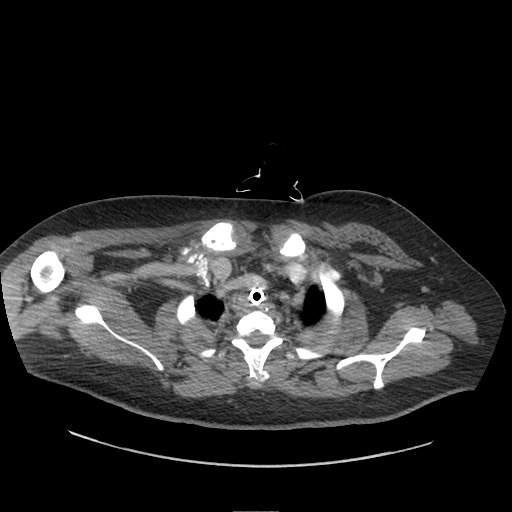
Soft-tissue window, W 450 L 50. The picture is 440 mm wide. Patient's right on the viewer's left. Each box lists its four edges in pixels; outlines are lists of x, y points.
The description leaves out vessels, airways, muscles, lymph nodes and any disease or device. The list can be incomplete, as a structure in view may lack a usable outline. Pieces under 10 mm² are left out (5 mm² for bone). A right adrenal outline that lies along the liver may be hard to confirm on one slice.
Transverse CT slice, 15-year-old boy, IV and oral contrast given.
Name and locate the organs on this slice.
- Right lung: outline (204, 296) (212, 296) (220, 302) (222, 309) (217, 317) (211, 318) (200, 313) (198, 309) (198, 302)
- Spinal canal: outline (257, 332) (263, 334) (266, 339) (262, 345) (254, 347) (248, 343) (247, 336)
- Esophagus: outline (264, 302) (274, 303) (276, 306) (275, 310) (272, 313) (262, 311) (259, 308) (259, 306) (261, 303)
- Left lung: outline (311, 286) (316, 286) (323, 295) (325, 301) (325, 311) (316, 322) (308, 325) (304, 323) (300, 315) (306, 294)
- Bones: outline (46, 251) (52, 251) (56, 254) (58, 260) (64, 269) (64, 274) (60, 282) (52, 290) (43, 292) (35, 285) (30, 273) (31, 267) (36, 258); outline (83, 305) (92, 305) (96, 307) (104, 323) (112, 332) (128, 342) (136, 344) (149, 352) (159, 361) (162, 368) (159, 369) (154, 361) (139, 347) (119, 339) (101, 324) (97, 322) (87, 324) (82, 323) (81, 320) (75, 314) (75, 311) (77, 308); outline (189, 296) (193, 298) (194, 314) (192, 317) (182, 323) (177, 317) (177, 310) (180, 304); outline (220, 222) (231, 225) (232, 230) (230, 235) (232, 241) (235, 243) (235, 246) (232, 249) (214, 250) (208, 247) (202, 240) (203, 235) (214, 225); left=202, top=349, right=214, bottom=356; outline (254, 311) (260, 311) (269, 316) (275, 326) (273, 334) (282, 339) (280, 344) (270, 350) (265, 359) (262, 369) (268, 374) (268, 377) (264, 379) (262, 379) (264, 376) (259, 373) (257, 374) (256, 378) (253, 376) (250, 377) (248, 372) (249, 367) (243, 352) (232, 343) (232, 340) (240, 338) (244, 340) (251, 348) (260, 349) (271, 339) (269, 334) (263, 333) (259, 329) (254, 329) (249, 334) (240, 335) (236, 326) (243, 316); outline (294, 233) (298, 234) (303, 241) (305, 246) (304, 250) (301, 255) (286, 256) (281, 253) (280, 250) (289, 237); outline (297, 348) (309, 350) (318, 355) (316, 357) (311, 358) (302, 358) (298, 355) (296, 350); outline (326, 279) (335, 285) (341, 292) (343, 297) (343, 308) (341, 312) (337, 315) (328, 307) (326, 302) (326, 297) (322, 286) (322, 282); outline (413, 327) (423, 329) (425, 331) (424, 336) (420, 342) (407, 343) (384, 364) (381, 372) (381, 381) (383, 384) (382, 386) (377, 388) (374, 386) (377, 371) (375, 365) (370, 361) (359, 360) (354, 361) (340, 368) (337, 367) (337, 365) (342, 360) (349, 357) (360, 354) (377, 355) (393, 351) (404, 338) (404, 336) (410, 328)
- Skin surface: outline (330, 190) (360, 190) (397, 202) (425, 223) (495, 289) (503, 304) (503, 318) (491, 355) (471, 389) (380, 423) (303, 426) (281, 431) (219, 429) (140, 415) (87, 393) (41, 379) (26, 367) (12, 334) (2, 297) (0, 252) (42, 220) (78, 204) (122, 196) (171, 194) (285, 200)